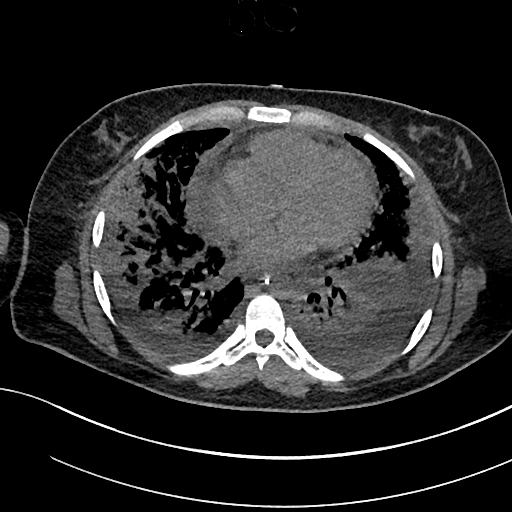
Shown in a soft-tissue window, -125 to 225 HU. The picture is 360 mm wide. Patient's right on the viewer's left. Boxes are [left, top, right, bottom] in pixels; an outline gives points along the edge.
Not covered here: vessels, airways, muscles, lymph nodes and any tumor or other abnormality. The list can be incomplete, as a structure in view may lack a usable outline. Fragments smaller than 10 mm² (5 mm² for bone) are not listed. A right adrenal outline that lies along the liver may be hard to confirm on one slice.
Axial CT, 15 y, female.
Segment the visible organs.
Vertebral canal: [255, 329, 273, 345]
Right lung: [153, 180, 165, 204]; outline 215,128 224,128 227,130 227,134 215,141 210,147 200,151 195,150 192,154 194,160 192,164 180,165 178,160 182,157 181,154 174,157 169,155 168,157 171,162 170,165 167,165 163,161 163,148 166,145 167,140 171,136 184,134 186,132 198,132 200,130 213,130; outline 234,279 237,279 243,287 243,295 241,299 233,307 231,312 226,317 223,317 221,319 221,321 217,324 212,332 210,333 204,329 199,329 198,327 201,322 212,317 212,309 210,306 215,295 223,290
Left lung: outline 353,136 382,152 393,163 397,171 397,177 406,190 403,196 406,203 399,213 402,222 400,243 405,250 402,256 399,256 393,249 383,248 380,240 374,242 362,257 357,255 357,250 364,239 376,229 376,219 384,212 383,201 390,194 390,185 379,177 378,167 368,155 352,144 349,138
Heart: outline 255,124 288,124 327,132 351,144 374,167 379,181 379,198 373,219 355,245 339,259 310,268 262,268 244,272 235,268 223,251 208,242 194,227 187,211 187,193 198,162 229,133
Esophagus: [256, 270, 277, 290]
Right breast: [89, 120, 134, 165]
Left breast: [410, 122, 441, 138]; [451, 134, 471, 173]
Bone: [92, 212, 104, 245]; outline 96,271 103,282 103,286 107,294 109,301 109,312 112,320 104,311 96,295 93,281 94,273; outline 185,117 190,120 190,124 187,127 165,137 135,158 137,152 149,139 176,121; outline 263,295 269,296 278,304 283,318 283,330 290,328 305,350 318,363 341,376 341,379 332,381 317,378 303,367 299,369 292,367 276,353 271,353 260,369 256,360 257,354 253,351 228,365 222,362 198,373 178,374 171,370 174,366 204,358 218,348 239,325 244,327 248,306 254,299 with a hole 263,327 274,333 273,341 265,348 259,346 254,338 255,331; [208, 107, 243, 119]; [248, 106, 289, 122]; [298, 112, 327, 126]; outline 367,134 394,151 405,162 413,175 412,176 406,172 381,149 367,140 364,137; outline 428,310 431,311 431,316 425,331 410,349 406,352 403,352 409,344 416,326 423,315; [432, 243, 442, 275]
Body surface (skin): outline 198,82 273,84 364,94 446,116 478,136 499,169 510,201 510,338 454,375 416,393 369,407 321,413 241,411 185,403 23,339 12,324 10,312 0,304 1,209 18,215 26,212 56,149 75,128 103,106 144,90